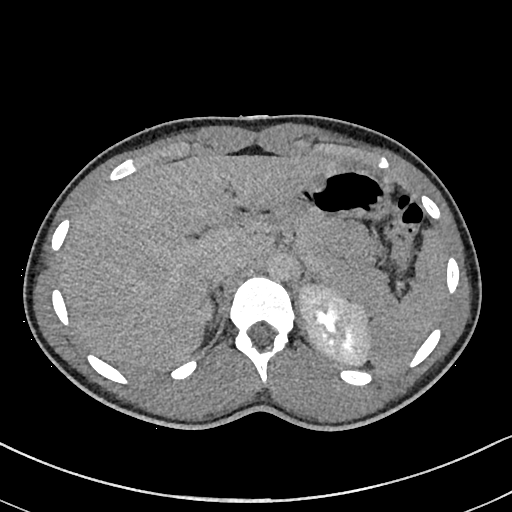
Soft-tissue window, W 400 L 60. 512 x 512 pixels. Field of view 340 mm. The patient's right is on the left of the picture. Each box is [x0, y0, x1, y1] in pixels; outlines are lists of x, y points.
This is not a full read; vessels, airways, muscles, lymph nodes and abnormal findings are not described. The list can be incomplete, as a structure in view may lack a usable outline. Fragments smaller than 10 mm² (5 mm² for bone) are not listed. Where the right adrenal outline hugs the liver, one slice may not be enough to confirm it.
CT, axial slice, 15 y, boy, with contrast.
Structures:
- Spinal canal: [250, 323, 272, 344]
- Liver: outline 212,156 321,158 333,163 302,182 275,207 238,204 229,209 222,223 225,228 260,234 270,243 206,295 202,307 201,338 187,358 158,371 138,371 114,365 86,346 66,305 62,264 70,231 97,196 125,178 159,164
- Spleen: outline 430,228 436,232 445,258 445,293 441,313 411,356 396,365 375,367 370,359 372,325 390,312 414,286 420,248
- Stomach: outline 338,168 362,170 382,180 391,197 389,213 380,219 333,216 299,228 284,227 281,223 281,211 290,197 310,179
- Pancreas: outline 298,234 304,234 343,262 385,273 389,290 397,301 395,305 385,313 370,319 359,303 327,287 304,266 294,248 294,241
- Duodenum: [224, 207, 281, 241]
- Small intestine: [303, 218, 383, 266]
- Large intestine: outline 404,193 409,195 420,205 424,211 424,218 414,238 407,267 403,272 400,272 393,264 391,258 392,244 385,237 383,231 392,217 394,202
- Right adrenal gland: [214, 289, 222, 327]
- Left adrenal gland: [302, 273, 311, 282]
- Right kidney: [204, 298, 215, 324]
- Left kidney: outline 306,284 323,286 340,298 362,308 371,333 369,353 362,365 357,366 333,359 319,353 311,345 304,329 299,305 300,290
- Bones: outline 64,220 67,220 69,223 68,230 61,245 55,250 52,247 52,236 56,228; [52, 290, 68, 324]; outline 89,355 96,357 116,369 124,377 126,382 116,382 97,372 88,361; outline 129,159 132,161 132,165 135,168 135,170 130,174 119,179 111,179 110,174 112,171 120,164; outline 189,361 194,361 196,364 195,368 189,375 182,379 176,379 172,377 171,373 174,370; outline 254,277 263,277 278,283 287,292 294,315 292,327 286,334 287,341 267,361 265,381 262,380 254,363 236,346 235,339 239,329 230,317 230,309 237,289 with a hole 262,319 271,324 279,333 274,339 273,349 260,354 252,347 246,330 253,323; [340, 370, 371, 385]; [379, 158, 388, 167]; outline 436,329 439,330 440,336 435,347 423,360 416,365 411,366 410,363 419,348 429,335; [422, 196, 439, 218]; [447, 258, 459, 292]
- Skin surface: outline 282,114 324,116 375,130 410,150 445,186 471,237 481,278 479,315 459,356 426,391 402,408 371,423 339,431 310,429 262,412 214,427 179,429 138,419 87,394 65,376 41,349 24,309 23,286 28,257 42,221 55,200 92,159 146,128 197,116